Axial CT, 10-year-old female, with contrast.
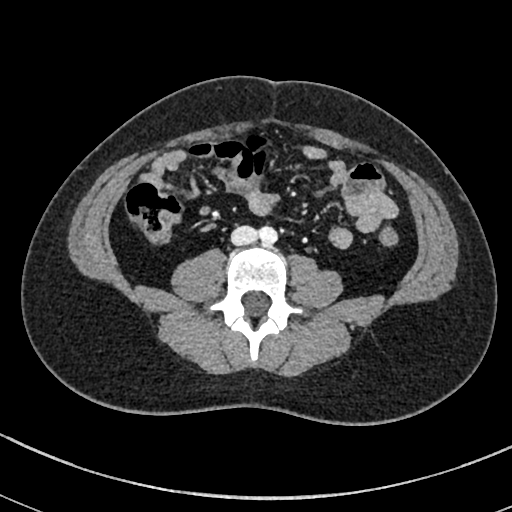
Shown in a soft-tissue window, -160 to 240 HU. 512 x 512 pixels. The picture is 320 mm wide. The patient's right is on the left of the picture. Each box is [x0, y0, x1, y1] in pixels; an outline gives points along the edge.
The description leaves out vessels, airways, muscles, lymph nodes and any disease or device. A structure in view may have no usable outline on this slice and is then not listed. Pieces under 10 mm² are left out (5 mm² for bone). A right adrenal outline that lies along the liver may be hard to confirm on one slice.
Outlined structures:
[{"structure": "small intestine", "location": ["outline 249,134 259,134 269,139 260,190 263,193 280,195 279,202 265,216 254,214 241,195 226,192 224,183 212,173 212,168 217,164 229,168 232,164 229,159 218,160 213,155 205,158 189,156 174,171 166,169 162,179 185,190 190,188 189,175 194,175 199,195 187,201 153,182 136,181 139,174 148,171 153,160 163,152 202,140 244,141", "[302, 144, 327, 159]", "outline 329,160 344,161 347,170 362,161 375,163 385,177 384,192 396,204 397,216 382,218 375,231 363,233 356,229 355,222 358,218 350,215 346,210 340,193 343,185 341,183 334,189 316,197 312,191 329,184 332,175 328,165", "[327, 225, 353, 249]"]},
{"structure": "large intestine", "location": ["outline 144,182 172,194 185,208 184,218 171,226 170,238 164,244 155,244 150,241 140,229 129,221 126,215 123,203 125,192 134,184", "[378, 223, 399, 246]"]},
{"structure": "skeleton", "location": ["outline 253,248 262,248 283,261 284,298 291,308 297,310 287,316 282,329 261,339 255,359 250,355 249,340 226,323 224,313 220,309 213,308 227,295 228,269 232,256 with a hole 250,289 263,290 272,300 268,319 256,331 253,331 242,317 243,307 240,298"]},
{"structure": "outer skin contour", "location": ["outline 223,76 302,80 351,92 407,126 455,178 475,211 489,247 497,286 497,307 493,332 483,358 470,377 445,399 417,415 375,425 322,423 255,407 144,415 111,409 86,399 57,378 37,355 24,325 20,289 28,248 48,204 73,170 134,115 181,88"]}]